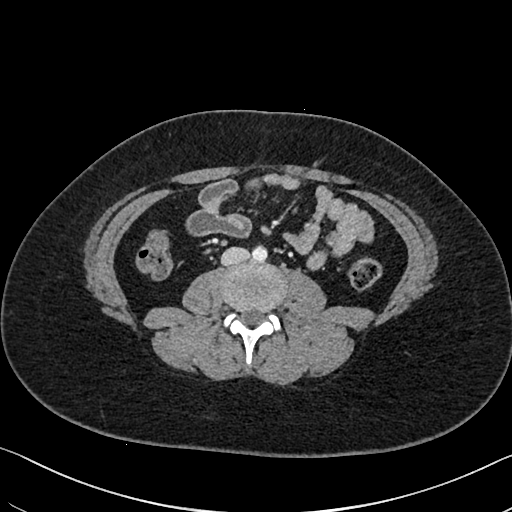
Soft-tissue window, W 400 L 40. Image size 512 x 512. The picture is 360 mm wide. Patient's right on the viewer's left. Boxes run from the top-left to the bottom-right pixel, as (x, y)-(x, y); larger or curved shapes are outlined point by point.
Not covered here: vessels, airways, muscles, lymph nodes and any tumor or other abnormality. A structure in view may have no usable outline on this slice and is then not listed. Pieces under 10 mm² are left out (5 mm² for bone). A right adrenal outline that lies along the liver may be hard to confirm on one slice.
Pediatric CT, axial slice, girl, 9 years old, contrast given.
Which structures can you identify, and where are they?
Small intestine: outline (223, 179) (233, 180) (237, 184) (238, 189) (234, 194) (221, 200) (218, 213) (222, 217) (233, 213) (245, 216) (252, 222) (250, 234) (246, 238) (220, 232) (210, 233) (200, 237) (189, 234) (185, 229) (184, 223) (192, 212) (202, 209) (197, 199) (199, 190) (210, 183); (243, 172)-(300, 192); outline (319, 185) (326, 187) (336, 198) (347, 200) (366, 210) (373, 219) (375, 236) (372, 243) (357, 240) (353, 249) (345, 255) (330, 257) (319, 268) (309, 270) (306, 267) (307, 259) (312, 253) (330, 247) (326, 239) (335, 229) (337, 222) (325, 214) (321, 218) (317, 240) (313, 248) (305, 255) (298, 253) (284, 239) (283, 234) (285, 232) (297, 234) (311, 224) (317, 207) (315, 194); about 33.3 cm² on this slice
Large intestine: (135, 228)-(173, 281); (347, 257)-(382, 291); about 11.8 cm² on this slice
Skeleton: outline (231, 314) (234, 314) (234, 317) (231, 320) (232, 322) (237, 320) (249, 330) (256, 329) (266, 321) (271, 323) (272, 322) (269, 318) (271, 315) (274, 315) (278, 319) (278, 329) (274, 329) (269, 334) (262, 334) (255, 341) (251, 352) (251, 361) (249, 363) (247, 363) (246, 361) (246, 347) (241, 334) (239, 332) (233, 333) (231, 331) (231, 322) (227, 325) (225, 325) (224, 323) (227, 316)
Outer skin contour: outline (210, 110) (297, 112) (329, 116) (363, 126) (414, 156) (478, 218) (491, 237) (510, 279) (511, 361) (493, 395) (472, 417) (438, 439) (406, 449) (333, 457) (268, 457) (149, 445) (102, 435) (55, 414) (21, 383) (1, 349) (1, 289) (14, 256) (35, 220) (79, 174) (116, 145) (160, 122)